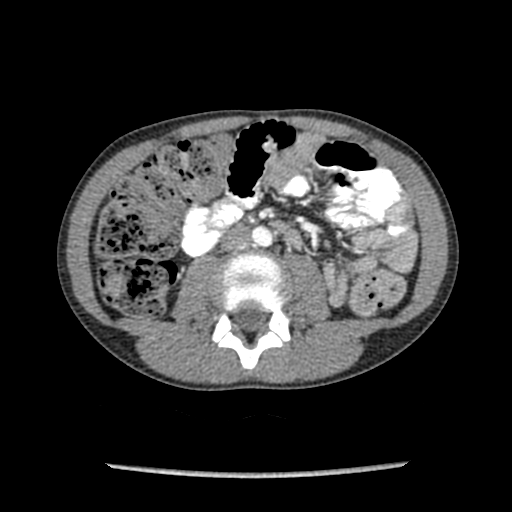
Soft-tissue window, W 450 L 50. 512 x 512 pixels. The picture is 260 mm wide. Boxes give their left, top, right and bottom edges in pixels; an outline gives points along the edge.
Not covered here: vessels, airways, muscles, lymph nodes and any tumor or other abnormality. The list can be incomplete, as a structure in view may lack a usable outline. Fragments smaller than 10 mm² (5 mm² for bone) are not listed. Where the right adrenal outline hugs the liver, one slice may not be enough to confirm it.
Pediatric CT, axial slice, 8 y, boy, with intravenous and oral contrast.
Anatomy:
Large intestine at outline (209, 133) (227, 133) (233, 137) (223, 188) (215, 197) (188, 207) (183, 215) (178, 247) (184, 270) (167, 307) (150, 318) (126, 315) (106, 301) (94, 267) (95, 223) (102, 200) (113, 182) (142, 158) (175, 141); left=351, top=267, right=405, bottom=314. The small intestine is at outline (262, 118) (284, 119) (308, 130) (339, 136) (370, 148) (386, 160) (397, 176) (417, 221) (417, 250) (409, 271) (401, 273) (377, 265) (357, 267) (349, 279) (346, 302) (339, 307) (331, 303) (322, 263) (329, 260) (343, 264) (354, 257) (354, 250) (348, 239) (323, 216) (330, 204) (331, 186) (328, 177) (318, 169) (309, 175) (308, 195) (299, 199) (268, 197) (227, 229) (203, 254) (196, 257) (187, 255) (181, 241) (186, 213) (226, 191) (239, 138) (238, 129). Bones at outline (248, 255) (266, 257) (277, 265) (278, 277) (271, 288) (280, 298) (279, 309) (287, 320) (289, 333) (289, 339) (279, 347) (265, 349) (252, 368) (242, 365) (234, 349) (220, 347) (212, 338) (216, 325) (223, 316) (229, 321) (230, 332) (248, 349) (253, 349) (258, 340) (270, 330) (269, 323) (273, 312) (259, 301) (247, 298) (240, 300) (231, 309) (226, 306) (226, 294) (230, 287) (250, 286) (270, 280) (264, 275) (249, 271) (226, 275) (233, 259). Skin surface: outline (294, 109) (329, 110) (367, 122) (408, 144) (427, 163) (445, 194) (457, 234) (456, 276) (441, 311) (416, 340) (389, 360) (359, 375) (315, 387) (195, 390) (158, 381) (126, 365) (81, 324) (66, 300) (58, 276) (60, 225) (83, 174) (113, 141) (149, 124) (215, 110) (277, 113).